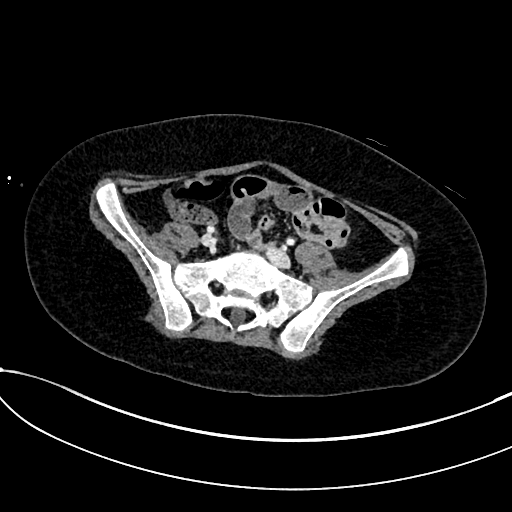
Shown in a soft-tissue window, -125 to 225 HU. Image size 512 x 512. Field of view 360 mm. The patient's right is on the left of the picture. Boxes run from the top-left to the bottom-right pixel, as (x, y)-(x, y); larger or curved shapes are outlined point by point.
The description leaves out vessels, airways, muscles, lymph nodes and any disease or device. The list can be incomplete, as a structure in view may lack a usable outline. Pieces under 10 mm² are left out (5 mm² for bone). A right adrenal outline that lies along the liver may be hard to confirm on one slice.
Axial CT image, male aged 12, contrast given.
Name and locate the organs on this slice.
Large intestine: outline (193, 177) (215, 178) (221, 180) (225, 185) (223, 193) (217, 199) (208, 202) (195, 202) (214, 211) (218, 219) (215, 224) (176, 221) (170, 216) (163, 202) (163, 193) (171, 188) (175, 182); 11.0 cm². Small intestine: outline (243, 174) (255, 174) (284, 184) (303, 186) (342, 203) (346, 209) (344, 219) (350, 226) (346, 244) (329, 249) (316, 241) (303, 240) (294, 229) (292, 213) (277, 207) (270, 196) (255, 200) (257, 208) (250, 218) (252, 228) (257, 228) (260, 218) (265, 215) (276, 220) (269, 231) (263, 230) (260, 233) (261, 239) (269, 243) (267, 250) (258, 251) (236, 239) (230, 233) (226, 219) (233, 201) (231, 183) with a hole (312, 223) (324, 233) (312, 234) (309, 231); 28.2 cm². Bones: outline (107, 184) (113, 184) (124, 217) (139, 240) (153, 255) (169, 264) (172, 283) (187, 304) (191, 317) (191, 321) (184, 328) (173, 330) (166, 326) (164, 309) (149, 268) (132, 244) (114, 227) (102, 211) (96, 194) (100, 188); outline (239, 253) (254, 254) (283, 274) (309, 286) (311, 299) (303, 307) (289, 311) (277, 326) (268, 321) (264, 326) (239, 330) (239, 326) (252, 322) (256, 317) (252, 309) (242, 305) (227, 305) (220, 310) (219, 314) (230, 326) (216, 317) (202, 315) (188, 299) (186, 294) (189, 291) (182, 290) (176, 283) (174, 276) (177, 267) (214, 261) with a hole (213, 278) (229, 290) (237, 287) (253, 296) (275, 288) (280, 297) (278, 306) (267, 313) (250, 299) (230, 295) (216, 297) (207, 287); outline (400, 248) (403, 249) (407, 256) (408, 271) (406, 274) (375, 281) (340, 300) (327, 313) (306, 341) (305, 347) (300, 351) (292, 351) (284, 346) (281, 334) (286, 326) (309, 307) (319, 293) (341, 289) (364, 278) (381, 267). Skin surface: outline (204, 114) (246, 114) (329, 128) (377, 148) (443, 192) (469, 224) (485, 269) (483, 316) (475, 336) (459, 358) (435, 377) (409, 387) (329, 397) (261, 397) (213, 391) (141, 371) (98, 353) (61, 327) (38, 299) (25, 259) (26, 213) (42, 178) (72, 148) (104, 132).